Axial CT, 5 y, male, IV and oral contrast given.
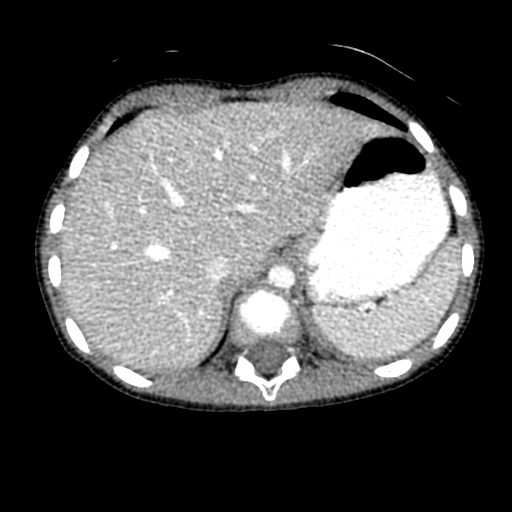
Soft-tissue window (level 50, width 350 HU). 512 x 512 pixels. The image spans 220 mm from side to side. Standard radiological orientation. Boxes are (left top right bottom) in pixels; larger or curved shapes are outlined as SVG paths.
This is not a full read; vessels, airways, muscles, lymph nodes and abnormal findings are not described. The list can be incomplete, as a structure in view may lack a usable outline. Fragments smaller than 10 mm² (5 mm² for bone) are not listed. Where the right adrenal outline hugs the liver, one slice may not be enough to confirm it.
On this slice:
- Liver: outline M234 102L321 104L382 123L385 130L368 133L350 148L315 217L269 252L266 268L229 288L217 338L197 362L165 372L134 369L100 350L80 326L68 304L63 277V232L72 192L91 159L124 131L150 120Z
- Spinal canal: (249 341 285 369)
- Stomach: outline M380 133L409 138L426 154L448 203L450 229L424 269L391 293L352 305L331 306L311 302L300 271L282 255V249L301 236L324 211L358 146L368 137Z
- Spleen: outline M450 238L459 242L458 274L452 299L433 330L408 351L385 357L349 355L335 347L314 322L311 308L315 305L368 313L388 296L416 281Z
- Left lung: outline M342 95L356 96L366 100L387 114L392 119V121H387L374 117L338 102L336 99L337 97Z
- Skeleton: (48 256 60 286); (50 204 64 232); (66 318 89 352); (69 147 88 178); (114 366 151 387); outline M240 357L244 358L253 366V372L255 375L267 382L279 376L282 373L283 364L291 357L295 358L299 369L294 376L284 380L279 385L275 392L274 398L269 400L264 397L261 389L256 384L241 379L235 373L238 360Z; (240 291 289 333); (375 359 411 377); (410 122 433 152); (433 313 458 347); (449 186 466 215); (461 244 473 275)
- Outer skin contour: outline M311 71L351 76L398 102L428 128L467 182L481 217L484 258L475 305L460 339L437 366L417 379L385 393L336 405L281 411L206 412L149 403L114 389L63 347L52 327L38 286L34 255L36 227L46 194L62 164L98 114L121 93L143 82L187 77L247 83Z